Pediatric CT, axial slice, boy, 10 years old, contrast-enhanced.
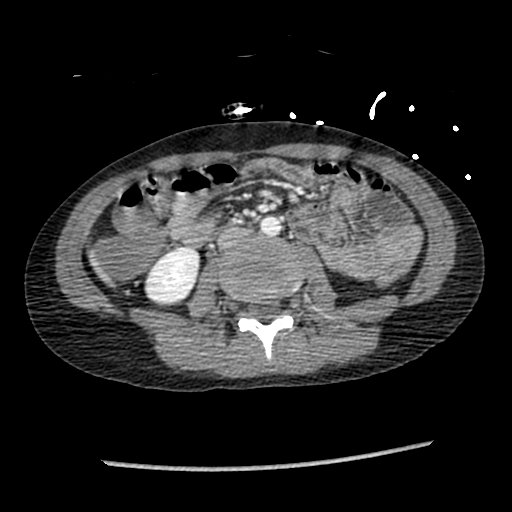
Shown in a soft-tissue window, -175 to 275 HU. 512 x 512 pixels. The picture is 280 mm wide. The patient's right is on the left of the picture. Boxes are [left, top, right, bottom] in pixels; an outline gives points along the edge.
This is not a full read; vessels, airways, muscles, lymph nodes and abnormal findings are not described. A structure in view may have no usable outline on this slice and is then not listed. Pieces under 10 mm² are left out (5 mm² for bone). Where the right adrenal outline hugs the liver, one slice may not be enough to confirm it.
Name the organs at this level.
Large intestine, small intestine and right kidney.
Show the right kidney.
At [145, 247, 199, 305].
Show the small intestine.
Outline 264,156 297,163 320,160 350,163 378,174 393,187 422,229 423,241 419,252 413,257 403,251 384,254 377,261 369,281 334,271 312,244 290,235 284,216 291,208 326,200 326,192 268,173 235,181 210,201 209,208 224,213 205,244 199,248 178,245 169,239 165,224 148,204 138,181 140,176 150,171 169,172 224,158.
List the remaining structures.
- Large intestine: outline 131,181 139,184 146,204 164,229 165,241 154,261 141,273 128,279 117,280 103,270 93,245 102,237 117,235 112,223 112,210; [374, 253, 411, 288]
- Skeleton: outline 284,315 289,315 292,318 292,326 290,328 285,327 277,331 271,343 271,354 269,358 267,357 262,341 255,333 249,330 240,331 239,329 238,322 240,318 252,318 262,325 267,326 274,320
- Outer skin contour: outline 245,120 299,120 360,134 412,157 443,181 470,212 483,245 483,284 465,320 442,342 404,365 361,379 323,385 167,391 98,377 58,357 36,332 24,291 28,255 46,220 87,179 130,152 191,128 218,121 231,124